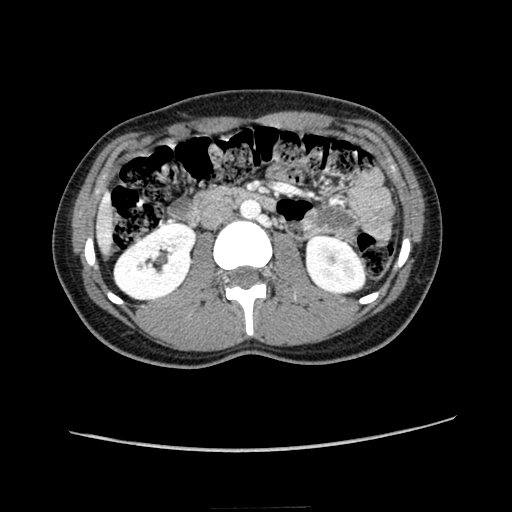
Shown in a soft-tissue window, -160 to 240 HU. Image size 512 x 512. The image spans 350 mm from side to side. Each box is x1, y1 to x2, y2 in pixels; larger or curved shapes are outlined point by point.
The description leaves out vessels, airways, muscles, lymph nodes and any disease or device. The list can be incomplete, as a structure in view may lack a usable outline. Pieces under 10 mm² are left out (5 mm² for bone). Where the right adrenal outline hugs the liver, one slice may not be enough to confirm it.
CT, axial slice, 15-year-old girl, contrast-enhanced.
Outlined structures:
| Structure | Location |
|---|---|
| Spinal canal | x1=231 y1=265 x2=257 y2=286 |
| Liver | x1=96 y1=192 x2=111 y2=258 |
| Duodenum | outline [217, 187, 238, 187, 253, 194, 271, 198, 274, 200, 273, 209, 271, 211, 268, 210, 261, 203, 252, 198, 244, 199, 235, 209, 224, 201, 213, 201, 208, 203, 202, 209, 198, 224, 194, 227, 191, 226, 189, 223, 189, 217, 194, 197, 201, 191, 208, 191] |
| Small intestine | x1=168 y1=199 x2=190 y2=221; outline [274, 163, 282, 164, 296, 170, 303, 175, 304, 181, 300, 184, 293, 184, 268, 179, 264, 177, 253, 179, 265, 167]; outline [376, 167, 382, 171, 384, 186, 394, 202, 391, 235, 386, 240, 364, 229, 359, 229, 352, 240, 327, 232, 316, 233, 304, 239, 297, 238, 287, 231, 283, 220, 275, 211, 276, 202, 287, 196, 317, 205, 347, 208, 347, 192, 354, 186, 356, 176] |
| Large intestine | outline [258, 124, 346, 138, 370, 151, 375, 164, 360, 173, 339, 177, 309, 175, 273, 161, 234, 184, 214, 181, 188, 189, 167, 205, 164, 223, 125, 249, 118, 252, 112, 249, 110, 193, 116, 183, 117, 172, 127, 159, 158, 144, 195, 135, 218, 137]; x1=356 y1=232 x2=395 y2=278 |
| Right kidney | outline [171, 224, 183, 224, 195, 235, 189, 250, 187, 273, 172, 290, 161, 297, 135, 299, 129, 296, 115, 282, 114, 268, 117, 261, 123, 253, 150, 233] |
| Left kidney | outline [318, 235, 337, 238, 355, 253, 364, 270, 364, 281, 359, 289, 346, 293, 331, 293, 320, 288, 312, 281, 307, 270, 306, 248, 308, 241] |
| Bones | x1=84 y1=239 x2=95 y2=264; x1=108 y1=293 x2=122 y2=303; x1=213 y1=221 x2=272 y2=270; outline [257, 284, 265, 285, 266, 295, 264, 298, 256, 298, 253, 302, 253, 332, 251, 335, 249, 335, 246, 332, 245, 328, 245, 316, 242, 306, 238, 301, 228, 299, 225, 296, 225, 292, 226, 288, 238, 286, 242, 289, 249, 289, 253, 285]; x1=360 y1=292 x2=378 y2=303; x1=398 y1=239 x2=409 y2=266 |
| Skin surface | outline [248, 88, 297, 90, 354, 102, 383, 116, 403, 135, 431, 178, 441, 212, 441, 251, 427, 293, 411, 320, 391, 341, 365, 355, 334, 363, 305, 365, 263, 355, 242, 355, 206, 367, 181, 369, 145, 363, 118, 353, 87, 328, 56, 273, 52, 234, 66, 185, 91, 147, 118, 124, 193, 96] |